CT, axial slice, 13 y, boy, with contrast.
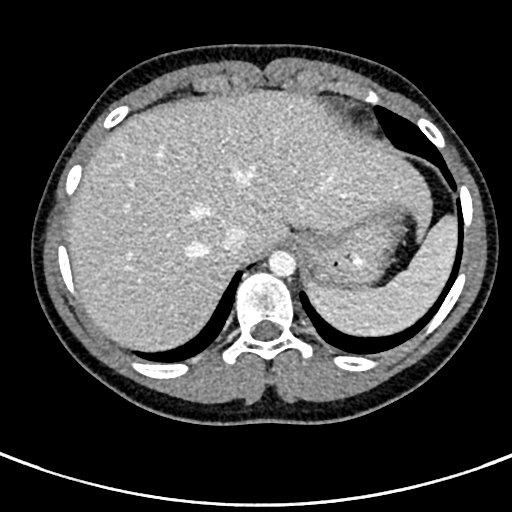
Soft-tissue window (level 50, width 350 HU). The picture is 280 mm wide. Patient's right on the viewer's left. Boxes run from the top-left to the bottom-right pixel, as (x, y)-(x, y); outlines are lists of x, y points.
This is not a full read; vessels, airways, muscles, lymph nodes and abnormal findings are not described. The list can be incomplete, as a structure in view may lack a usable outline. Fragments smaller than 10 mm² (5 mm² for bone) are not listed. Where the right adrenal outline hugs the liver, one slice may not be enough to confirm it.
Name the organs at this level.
Vertebral canal, right lung, left lung, heart, liver, spleen and stomach.
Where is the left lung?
Outline (456, 262) (457, 266) (453, 279) (426, 323) (404, 341) (381, 351) (356, 353) (347, 351) (328, 342) (319, 333) (301, 299) (301, 295) (303, 294) (319, 317) (342, 334) (355, 338) (385, 338) (399, 334) (412, 327) (432, 309) (445, 290) (453, 274); outline (376, 107) (384, 108) (404, 118) (420, 130) (443, 159) (445, 167) (452, 179) (452, 184) (449, 183) (442, 170) (437, 165) (421, 155) (397, 147) (391, 141) (376, 115); area 11.1 cm².
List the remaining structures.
Vertebral canal: (252, 320)-(278, 340)
Right lung: outline (236, 276) (238, 278) (235, 290) (233, 292) (233, 300) (231, 302) (229, 312) (217, 334) (200, 351) (183, 359) (176, 359) (174, 361) (160, 361) (148, 357) (148, 355) (152, 354) (163, 354) (165, 352) (177, 350) (191, 342) (212, 319) (222, 297); area 4.2 cm²
Heart: outline (336, 97) (349, 98) (366, 105) (373, 112) (377, 120) (378, 127) (376, 131) (373, 134) (362, 131) (354, 127) (335, 113) (331, 108) (330, 103); area 3.3 cm²
Liver: outline (270, 91) (300, 93) (323, 102) (344, 123) (407, 160) (424, 179) (432, 201) (431, 219) (423, 237) (416, 240) (413, 218) (406, 210) (396, 208) (380, 210) (337, 231) (293, 228) (279, 244) (233, 271) (205, 324) (184, 343) (150, 352) (133, 350) (110, 339) (95, 325) (80, 300) (68, 248) (70, 209) (89, 160) (117, 128) (155, 108) (188, 100); area 168.6 cm²
Spleen: outline (449, 212) (456, 221) (456, 246) (451, 269) (433, 303) (415, 322) (384, 335) (355, 336) (341, 331) (317, 311) (308, 291) (308, 282) (334, 289) (382, 286) (409, 265) (432, 227); area 23.3 cm²
Stomach: outline (381, 213) (400, 214) (404, 221) (399, 245) (381, 277) (375, 283) (363, 286) (319, 283) (312, 275) (296, 234) (337, 234); area 16.0 cm²
Bone: outline (60, 246) (62, 246) (65, 249) (68, 257) (73, 286) (72, 291) (66, 285) (60, 270) (58, 260) (58, 249); (66, 165)-(81, 193); (104, 106)-(127, 127); (133, 363)-(187, 378); outline (255, 274) (268, 274) (285, 286) (289, 294) (292, 314) (288, 330) (295, 338) (311, 348) (311, 355) (304, 357) (296, 347) (287, 347) (271, 358) (264, 358) (252, 351) (240, 352) (232, 363) (228, 363) (223, 358) (224, 352) (242, 334) (237, 309) (238, 291) (241, 285) with a hole (270, 319) (283, 326) (282, 334) (277, 339) (267, 342) (254, 340) (249, 334) (249, 329) (260, 320); (334, 356)-(374, 371); (366, 92)-(377, 102); outline (421, 119) (427, 120) (436, 127) (443, 138) (442, 146) (436, 145) (422, 131) (418, 124) (418, 122); outline (462, 274) (464, 276) (464, 283) (457, 299) (440, 323) (429, 332) (428, 328) (430, 324) (440, 309) (454, 283); (460, 186)-(472, 225)
Body surface (skin): outline (232, 42) (323, 46) (367, 58) (398, 72) (429, 99) (455, 131) (479, 167) (489, 190) (497, 221) (499, 251) (493, 284) (479, 318) (451, 358) (422, 385) (400, 399) (359, 417) (319, 425) (270, 422) (200, 425) (158, 415) (131, 403) (93, 377) (60, 342) (38, 300) (30, 259) (36, 211) (60, 153) (96, 99) (121, 74) (143, 60) (181, 48)